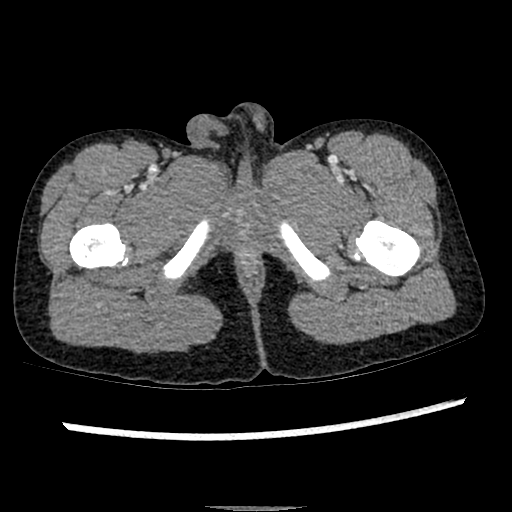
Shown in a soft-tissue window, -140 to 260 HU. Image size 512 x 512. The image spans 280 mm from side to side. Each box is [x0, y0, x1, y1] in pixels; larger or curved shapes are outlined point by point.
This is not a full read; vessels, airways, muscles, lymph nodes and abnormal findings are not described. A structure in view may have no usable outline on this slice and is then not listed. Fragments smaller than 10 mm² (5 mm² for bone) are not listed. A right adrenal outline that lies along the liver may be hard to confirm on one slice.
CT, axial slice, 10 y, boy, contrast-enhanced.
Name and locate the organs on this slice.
[{"structure": "right proximal femur", "location": ["[69, 223, 128, 268]"]},
{"structure": "gonad (testis)", "location": ["[187, 116, 213, 144]"]},
{"structure": "left proximal femur", "location": ["outline 370,220 385,222 407,232 413,237 420,248 420,254 411,269 402,275 393,277 381,272 366,261 357,261 355,259 354,254 360,251 355,243 356,239 364,225"]},
{"structure": "other bones", "location": ["outline 204,220 207,222 208,229 206,237 195,256 180,276 175,278 167,277 164,273 164,266 182,248 197,225", "outline 283,223 286,223 312,254 327,267 329,274 325,278 318,280 313,279 305,272 298,263 281,236 280,227"]},
{"structure": "outer skin contour", "location": ["outline 246,103 265,110 276,132 285,138 337,120 374,119 403,126 423,140 447,175 481,273 484,306 477,326 463,337 429,351 318,379 263,376 245,382 216,385 166,385 81,372 56,365 36,354 18,329 13,285 24,207 45,164 65,145 87,134 131,128 175,138 200,115 220,114"]}]